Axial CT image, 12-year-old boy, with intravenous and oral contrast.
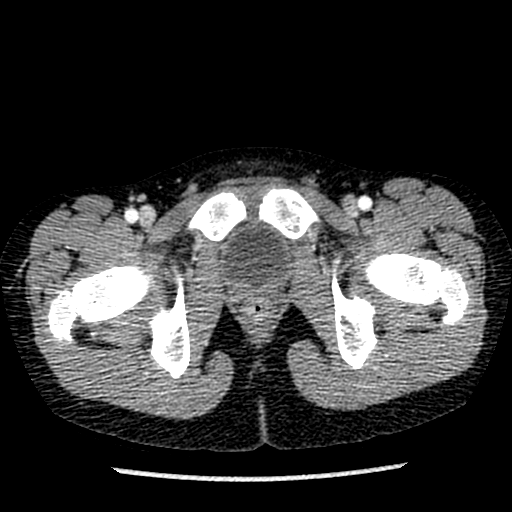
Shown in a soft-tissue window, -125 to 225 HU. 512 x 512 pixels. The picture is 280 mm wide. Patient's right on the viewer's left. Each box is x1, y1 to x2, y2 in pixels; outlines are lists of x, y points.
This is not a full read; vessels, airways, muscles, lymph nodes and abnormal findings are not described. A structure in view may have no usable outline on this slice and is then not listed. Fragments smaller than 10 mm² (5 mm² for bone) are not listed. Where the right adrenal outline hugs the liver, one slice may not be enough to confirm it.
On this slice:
Urinary bladder: outline [254, 222, 265, 224, 278, 232, 285, 241, 291, 258, 286, 280, 279, 287, 262, 293, 246, 292, 231, 287, 225, 282, 220, 271, 222, 249, 229, 236, 243, 224]; 12.1 cm²
Rectum: x1=240 y1=296 x2=275 y2=332; 3.0 cm²
Right proximal femur: outline [117, 267, 132, 267, 146, 276, 148, 287, 141, 298, 123, 311, 97, 321, 77, 316, 69, 327, 71, 340, 58, 338, 52, 332, 48, 320, 54, 298, 61, 292, 70, 292, 83, 280]; 12.0 cm²
Left proximal femur: outline [385, 254, 399, 254, 427, 260, 442, 269, 457, 272, 463, 279, 467, 291, 467, 304, 459, 318, 450, 323, 442, 321, 442, 317, 448, 312, 448, 306, 441, 298, 431, 303, 407, 301, 380, 290, 366, 280, 363, 275, 366, 263]; 12.3 cm²
Other bones: outline [178, 278, 181, 278, 184, 308, 186, 310, 185, 319, 188, 325, 190, 358, 183, 373, 174, 378, 158, 364, 151, 354, 153, 334, 150, 322, 161, 310, 169, 311, 174, 306, 178, 294]; x1=189 y1=192 x2=245 y2=240; x1=259 y1=189 x2=317 y2=239; outline [334, 275, 340, 291, 346, 299, 352, 300, 354, 296, 357, 296, 367, 301, 374, 310, 372, 326, 377, 341, 363, 364, 358, 368, 351, 366, 341, 356, 338, 349, 332, 293]
Skin surface: outline [252, 146, 304, 150, 369, 170, 438, 174, 467, 186, 489, 207, 510, 237, 510, 299, 485, 368, 459, 407, 418, 427, 359, 443, 315, 449, 266, 448, 221, 453, 162, 449, 123, 441, 79, 427, 49, 406, 22, 359, 1, 298, 1, 245, 19, 221, 34, 206, 57, 194, 94, 186, 126, 184, 200, 154]